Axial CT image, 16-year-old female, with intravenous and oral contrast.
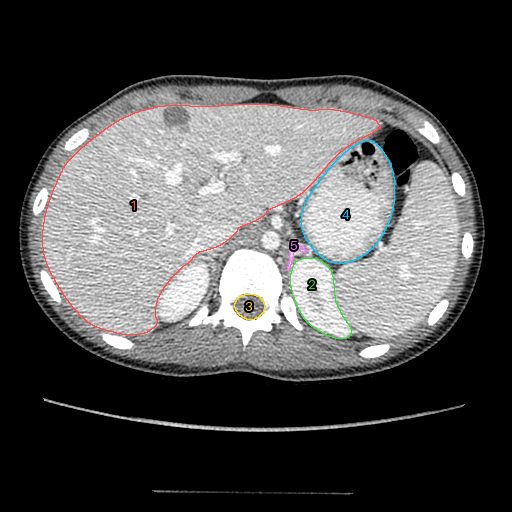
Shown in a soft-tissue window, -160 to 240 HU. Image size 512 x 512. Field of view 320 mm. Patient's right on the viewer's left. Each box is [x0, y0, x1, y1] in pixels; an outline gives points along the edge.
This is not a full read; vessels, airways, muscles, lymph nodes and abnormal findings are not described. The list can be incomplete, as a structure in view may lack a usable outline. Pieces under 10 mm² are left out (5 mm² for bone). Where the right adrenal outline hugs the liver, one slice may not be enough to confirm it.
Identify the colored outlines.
1: liver
2: left kidney
3: spinal canal
4: stomach
5: left adrenal gland
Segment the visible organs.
Spinal canal: [234, 294, 264, 319]. The liver is at outline 233,104 334,109 373,118 380,127 341,151 302,193 239,227 222,244 197,253 161,291 155,307 157,323 149,331 121,334 90,324 65,298 43,254 44,216 62,168 93,137 134,112 165,105. Spleen: outline 423,160 429,160 441,169 453,199 457,221 453,272 440,297 415,324 395,335 368,336 356,329 342,311 336,277 342,268 370,258 388,247 404,211 414,169. The stomach is at outline 364,140 376,143 389,160 394,177 393,209 383,234 373,248 353,261 331,262 321,257 306,240 301,228 302,208 331,165 345,151. Large intestine at outline 391,126 397,126 408,132 416,140 420,148 419,156 413,166 409,182 403,189 399,189 396,185 396,177 392,162 380,142 380,137 383,132. Right adrenal gland: [197, 254, 217, 279]. Left adrenal gland at outline 293,240 307,250 305,252 302,252 296,249 293,253 289,270 287,270 289,260 289,247 290,242. Right kidney: [158, 262, 209, 322]. Left kidney: outline 310,257 322,261 331,270 335,300 351,328 351,334 346,338 335,338 322,333 311,326 298,310 290,287 290,273 295,261. Bones at [33, 188, 48, 214]; outline 43,270 50,277 58,291 60,297 60,300 58,302 49,294 41,280 40,273; outline 83,129 87,130 87,137 73,149 66,149 66,142 74,134; [102, 333, 132, 349]; outline 241,249 265,254 277,268 282,284 275,311 279,321 277,323 273,321 269,331 254,331 245,345 241,332 234,326 225,326 222,318 215,325 211,322 205,324 202,322 195,326 189,324 204,306 207,308 208,316 219,310 222,272 229,258 with a hole 242,293 254,293 265,303 267,309 257,319 242,319 230,305 230,302; outline 284,295 286,297 290,297 294,302 297,320 302,327 300,330 289,322 280,307 281,300; [360, 344, 389, 358]; [419, 122, 439, 143]; outline 442,300 446,300 448,302 445,311 433,324 429,324 428,318 430,312; [451, 173, 465, 195]; [461, 232, 473, 258]. Skin surface: outline 173,74 235,78 360,76 396,90 429,111 449,133 467,161 483,212 484,240 479,272 469,299 451,328 424,353 401,365 369,377 328,383 279,381 243,371 204,377 151,375 102,359 61,331 36,301 22,266 19,225 28,184 45,151 75,120 132,84.